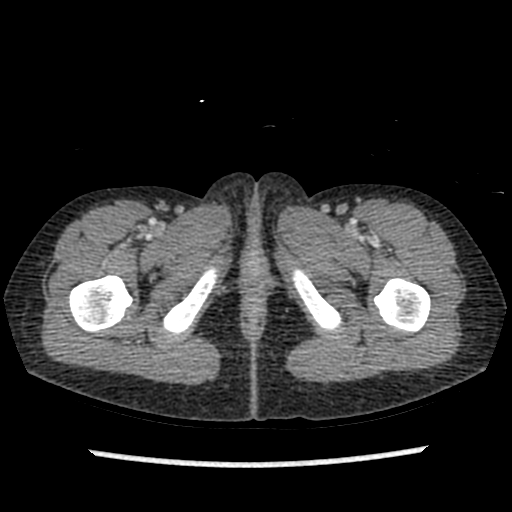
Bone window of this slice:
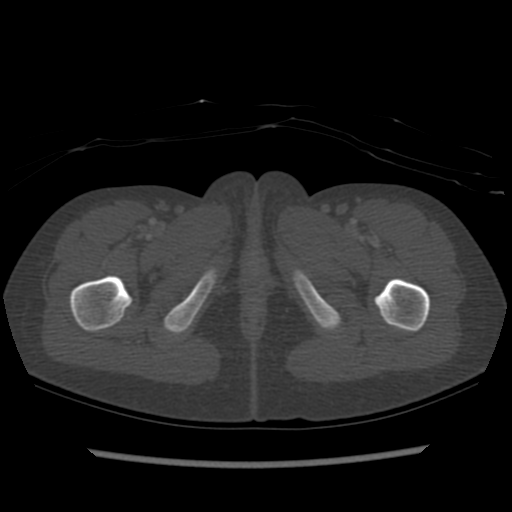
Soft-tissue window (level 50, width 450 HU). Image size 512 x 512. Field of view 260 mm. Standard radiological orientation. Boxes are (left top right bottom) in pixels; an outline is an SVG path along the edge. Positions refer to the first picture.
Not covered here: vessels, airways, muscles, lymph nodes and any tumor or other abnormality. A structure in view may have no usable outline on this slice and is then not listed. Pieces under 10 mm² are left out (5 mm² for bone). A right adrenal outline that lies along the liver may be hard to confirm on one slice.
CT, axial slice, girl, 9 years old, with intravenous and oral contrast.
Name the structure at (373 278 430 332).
Left proximal femur.
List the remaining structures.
Rectum: (243 293 264 321)
Right proximal femur: outline M111 275H116L122 280L132 302L125 307L123 317L116 323L101 329L84 330L72 315L69 300L70 291L84 282L106 278Z
Other bones: outline M211 269L215 271L214 283L191 323L186 329L178 333L166 329L164 327V318L167 314L173 307L180 303L190 293L200 278L208 270Z; outline M296 270L301 271L307 277L320 296L338 313L340 322L336 327L332 329H327L322 327L315 320L295 285L293 278L294 272Z
Skin surface: outline M234 173L285 174L310 190L347 184L403 186L423 192L443 204L462 223L481 250L504 299L499 332L483 368L449 389L377 413L324 421L241 423L192 421L133 411L62 389L29 370L10 326L4 291L28 244L56 211L78 196L96 190L160 186L198 193L218 179Z